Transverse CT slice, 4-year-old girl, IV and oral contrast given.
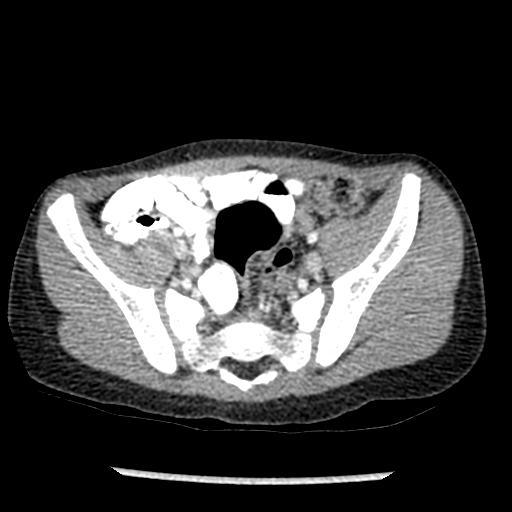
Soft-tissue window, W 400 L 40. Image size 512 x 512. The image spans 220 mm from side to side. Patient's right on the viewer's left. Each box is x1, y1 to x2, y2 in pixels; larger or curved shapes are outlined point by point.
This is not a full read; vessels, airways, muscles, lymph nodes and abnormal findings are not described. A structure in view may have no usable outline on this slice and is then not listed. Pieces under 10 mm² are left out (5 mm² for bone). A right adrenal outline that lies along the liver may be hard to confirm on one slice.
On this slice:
- Small intestine: outline [249, 169, 267, 170, 295, 179, 314, 179, 309, 193, 311, 211, 306, 220, 290, 225, 284, 223, 263, 199, 248, 196, 231, 201, 214, 212, 209, 251, 215, 260, 232, 270, 238, 283, 237, 301, 228, 312, 216, 312, 201, 294, 196, 281, 202, 268, 192, 260, 185, 240, 170, 229, 154, 229, 135, 245, 125, 247, 102, 227, 100, 213, 105, 202, 116, 190, 135, 180, 152, 176, 202, 177]
- Large intestine: outline [246, 198, 263, 202, 282, 225, 305, 242, 307, 248, 299, 285, 283, 319, 265, 321, 259, 318, 244, 302, 240, 282, 232, 268, 216, 258, 211, 249, 214, 215, 228, 204]; x1=312 y1=172 x2=368 y2=217
- Skeleton: outline [65, 194, 72, 196, 83, 234, 103, 264, 124, 283, 153, 288, 160, 319, 174, 348, 175, 369, 172, 372, 161, 371, 148, 361, 116, 301, 64, 243, 47, 211]; outline [170, 288, 195, 300, 203, 310, 203, 316, 195, 324, 199, 337, 213, 336, 241, 322, 262, 324, 273, 332, 293, 336, 299, 332, 299, 323, 293, 313, 294, 304, 319, 288, 324, 302, 315, 327, 308, 333, 311, 337, 309, 359, 300, 368, 289, 371, 273, 353, 250, 360, 225, 355, 212, 368, 196, 369, 184, 357, 181, 349, 184, 342, 169, 325, 164, 304, 166, 291]; x1=220 y1=369 x2=276 y2=390; outline [406, 174, 413, 174, 420, 179, 417, 221, 411, 243, 373, 291, 345, 349, 334, 361, 324, 366, 316, 361, 316, 353, 320, 331, 334, 299, 332, 284, 357, 267, 381, 240, 392, 220, 402, 179]
- Outer skin contour: outline [216, 138, 289, 140, 357, 152, 407, 153, 424, 158, 440, 169, 467, 211, 481, 259, 486, 334, 481, 352, 470, 370, 451, 387, 430, 397, 380, 401, 328, 421, 287, 426, 237, 425, 165, 417, 89, 401, 39, 382, 28, 370, 16, 344, 8, 314, 8, 292, 16, 252, 28, 217, 40, 195, 54, 181, 73, 172]